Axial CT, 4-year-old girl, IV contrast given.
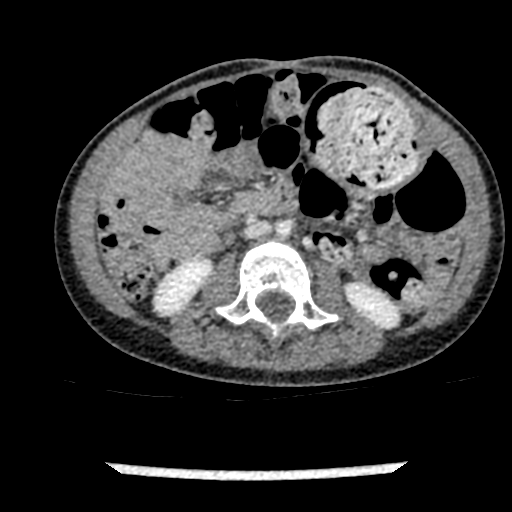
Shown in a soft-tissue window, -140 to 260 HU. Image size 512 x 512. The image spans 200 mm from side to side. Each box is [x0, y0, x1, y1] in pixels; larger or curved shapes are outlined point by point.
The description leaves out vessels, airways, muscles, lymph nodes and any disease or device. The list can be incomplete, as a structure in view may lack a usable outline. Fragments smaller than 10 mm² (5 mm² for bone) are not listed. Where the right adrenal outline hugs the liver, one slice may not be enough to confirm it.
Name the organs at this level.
Small intestine, large intestine, right kidney and left kidney.
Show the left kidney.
Outline 352,281 365,284 387,297 399,310 399,324 395,327 386,329 376,325 353,309 348,303 344,292 345,284.
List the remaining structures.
Small intestine: outline 275,125 294,129 305,151 305,166 295,198 297,214 271,216 249,211 241,216 236,228 221,235 219,248 212,253 184,261 173,260 159,272 153,250 161,242 164,230 148,221 134,230 127,226 120,216 128,207 125,195 115,196 110,209 100,204 111,170 146,130 203,153 216,153 253,142; outline 382,193 391,194 397,216 413,232 439,236 463,224 459,252 451,277 443,293 429,304 427,277 415,262 397,254 389,254 377,260 366,260 361,259 356,252 358,244 374,243 377,239 371,221 371,204 373,198
Large intestine: outline 100,210 114,212 131,231 136,231 143,224 156,226 162,231 159,241 151,248 153,271 145,294 140,299 129,300 116,286 106,269 97,231 97,217; [112, 196, 127, 211]; outline 278,68 361,80 389,90 410,108 459,174 466,193 466,210 463,219 446,231 429,233 410,228 396,210 394,194 380,190 352,192 346,217 323,225 348,237 354,257 361,262 373,263 390,256 412,262 422,272 427,285 427,298 422,306 404,304 317,255 309,238 310,226 298,210 297,198 306,173 308,155 303,137 294,127 272,123 253,140 207,151 166,137 148,124 151,113 165,102 186,96 208,84
Right kidney: outline 197,258 207,259 212,264 204,281 179,310 169,315 155,313 152,306 153,298 161,280 177,266
Bones: outline 270,241 287,245 298,254 308,273 312,301 324,312 335,314 338,317 335,321 312,329 303,322 286,323 296,302 288,292 278,286 262,290 254,300 266,319 276,325 275,335 274,330 265,322 250,318 237,324 217,312 216,308 228,306 238,296 241,263 247,252
Skin surface: outline 328,56 369,60 400,73 451,113 485,153 503,203 508,240 493,289 476,319 452,344 413,367 374,379 318,387 261,387 202,379 148,363 106,341 86,322 70,299 55,252 54,222 58,199 66,176 84,147 128,107 201,70 230,62 292,63